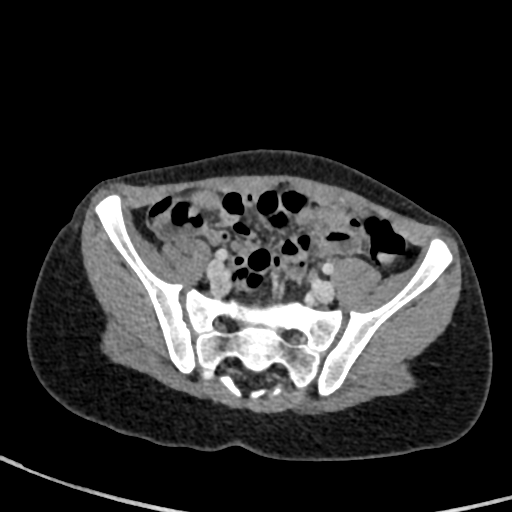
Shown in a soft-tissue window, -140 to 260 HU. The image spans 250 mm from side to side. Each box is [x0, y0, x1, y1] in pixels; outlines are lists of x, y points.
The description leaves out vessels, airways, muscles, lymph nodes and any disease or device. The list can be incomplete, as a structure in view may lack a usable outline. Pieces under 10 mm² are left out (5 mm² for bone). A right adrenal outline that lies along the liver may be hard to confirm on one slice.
Transverse CT slice, girl aged 5, contrast given.
Outlined structures:
The small intestine is at outline 198,189 218,195 230,190 294,189 360,206 367,210 360,218 362,242 359,249 350,254 310,254 305,274 298,280 279,268 267,269 263,272 265,280 262,285 254,291 245,291 230,280 231,260 236,253 231,242 214,246 205,235 209,229 226,230 232,238 234,233 222,224 218,210 203,209 195,204 192,193. Large intestine: outline 168,194 190,200 206,220 205,231 175,239 162,239 151,232 145,223 146,211 156,200; outline 369,214 387,218 391,221 395,229 405,237 406,250 402,259 396,259 387,266 377,265 371,260 368,254 369,239 362,228 362,218. Bones: outline 111,195 116,195 120,199 125,230 144,265 162,281 182,286 178,292 178,302 182,311 182,320 190,333 194,358 194,366 189,372 181,371 172,361 145,286 110,239 95,210 102,200; outline 435,239 446,245 451,261 425,289 379,325 341,384 332,392 320,393 319,372 299,387 285,365 273,361 260,370 254,370 237,355 225,357 215,365 211,375 205,377 207,369 198,362 196,348 200,334 194,329 186,308 187,294 191,290 250,310 293,303 317,311 339,310 340,325 330,344 320,353 321,370 341,339 350,320 350,312 370,312 393,299 415,275 with a hole 220,313 229,314 239,324 235,335 224,336 212,329 211,322 with a hole 278,326 301,330 308,337 308,343 296,347 281,343 274,331; [221, 376, 240, 395]; [253, 391, 262, 396]. Skin surface at outline 261,148 308,152 351,166 438,216 458,234 479,282 492,350 487,399 475,423 461,437 441,447 406,455 326,463 271,459 238,448 189,450 123,435 83,419 61,405 40,383 30,363 26,344 30,300 52,242 86,194 101,182 124,174.